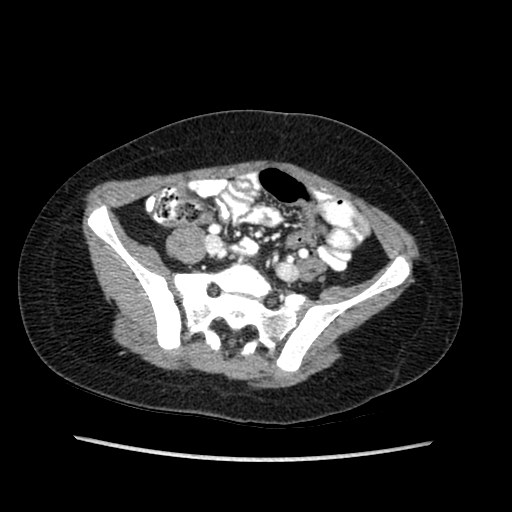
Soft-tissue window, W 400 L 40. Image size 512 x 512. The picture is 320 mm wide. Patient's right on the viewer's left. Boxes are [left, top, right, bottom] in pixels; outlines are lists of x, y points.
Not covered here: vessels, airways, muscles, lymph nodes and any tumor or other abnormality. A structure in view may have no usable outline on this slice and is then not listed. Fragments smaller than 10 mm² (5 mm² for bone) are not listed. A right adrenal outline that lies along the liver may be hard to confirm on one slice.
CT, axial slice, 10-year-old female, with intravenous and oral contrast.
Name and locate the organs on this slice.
- Large bowel: [145, 180, 212, 228]; outline 266,166 274,166 294,175 310,193 311,198 308,203 314,218 316,234 315,246 306,244 295,249 286,249 287,236 304,227 305,216 300,204 289,205 281,203 263,188 258,178 258,172; area 17.4 cm²
- Small bowel: outline 249,172 255,173 257,182 262,190 255,195 257,199 253,203 274,207 283,218 281,222 266,226 246,222 233,224 229,221 221,221 215,198 212,196 202,197 197,191 197,179 227,181; [229, 236, 259, 258]; outline 311,191 324,192 346,199 365,217 369,224 369,235 351,252 351,257 343,271 331,268 318,254 318,248 326,242 326,230 317,215 318,200; area 23.5 cm²
- Bone: outline 102,206 105,206 113,230 124,249 140,265 160,275 166,281 167,288 171,292 179,312 179,345 176,348 166,349 159,344 155,314 138,278 125,260 88,224 88,218 93,211; outline 238,264 255,270 269,285 269,289 259,297 243,292 230,294 256,300 273,312 281,309 286,297 291,294 304,298 295,311 295,325 281,338 280,334 285,326 279,322 284,323 285,316 275,314 264,320 264,331 274,344 272,347 259,339 260,332 254,324 247,323 234,328 222,316 216,316 207,326 219,339 217,349 207,343 203,331 190,330 183,297 176,287 174,277 177,274 218,274 with a hole 210,281 214,281 222,289 216,296 210,296 205,289; [242, 342, 256, 354]; outline 397,257 402,257 409,269 408,274 400,283 367,297 338,314 310,344 297,369 287,371 277,364 286,342 311,307 339,303 357,296 374,284
- Body surface (skin): outline 226,110 298,112 337,120 386,146 425,186 451,232 462,290 461,317 455,337 428,371 398,389 338,415 294,425 240,424 148,411 110,401 67,383 39,357 20,314 18,266 28,232 45,204 71,176 103,154 179,120